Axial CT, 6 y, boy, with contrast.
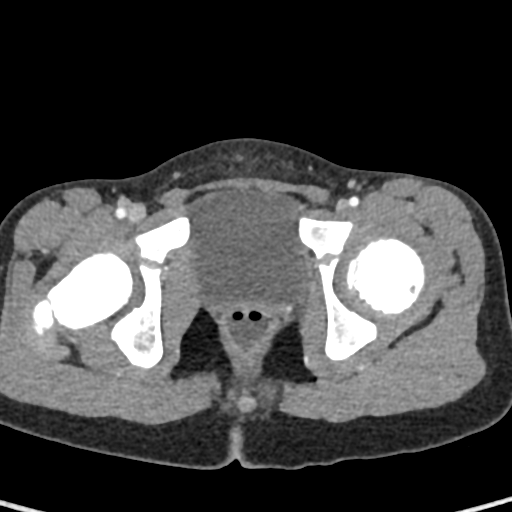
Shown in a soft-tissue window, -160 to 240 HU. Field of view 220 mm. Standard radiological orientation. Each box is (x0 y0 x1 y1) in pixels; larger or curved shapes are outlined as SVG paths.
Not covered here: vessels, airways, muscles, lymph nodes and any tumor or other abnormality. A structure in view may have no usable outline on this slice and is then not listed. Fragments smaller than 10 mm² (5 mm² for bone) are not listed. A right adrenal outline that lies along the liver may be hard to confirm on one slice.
On this slice:
- Bladder: outline M227 191L278 194L295 201L296 232L304 271V291L298 304L213 305L197 295L191 275V208L203 196Z
- Rectum: (220 306 277 368)
- Upper right femur: outline M98 254H111L128 268L132 284L127 300L106 317L80 327L65 325L53 315L52 324L38 334L34 322L35 307L46 301L48 294L77 265Z
- Upper left femur: outline M382 239L396 240L408 246L417 255L423 267L421 289L408 307L396 313L374 309L360 298L356 290L348 286L349 263L369 244Z
- Remaining bones: outline M141 265L160 270L159 327L162 355L155 364L147 368L133 364L111 337L114 326L144 301L145 283L140 270Z; outline M179 217L186 218L189 224V234L185 243L179 247L170 249L161 262L143 257L141 255V249L136 242V238Z; (299 218 352 258); outline M335 258H337V262L331 283L335 296L349 311L371 322L376 327L374 339L351 355L340 360H333L325 351L328 316L319 269L320 264L328 265Z
- Body surface (skin): outline M236 138L288 144L349 167L433 178L461 189L479 204L495 230L510 275V280H507L511 309L509 415L469 437L432 449L291 470L169 467L76 449L1 427V215L28 195L48 186L73 180L131 176L193 148Z